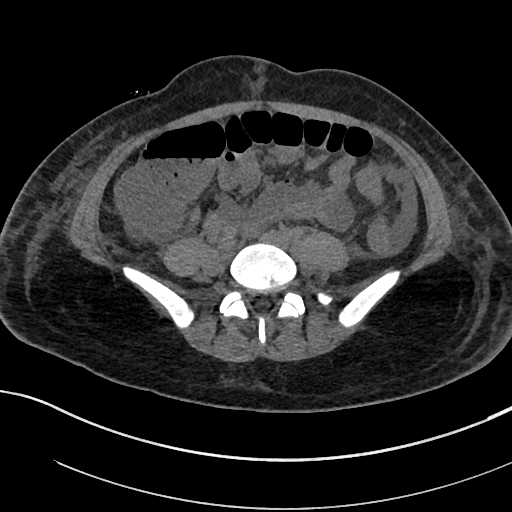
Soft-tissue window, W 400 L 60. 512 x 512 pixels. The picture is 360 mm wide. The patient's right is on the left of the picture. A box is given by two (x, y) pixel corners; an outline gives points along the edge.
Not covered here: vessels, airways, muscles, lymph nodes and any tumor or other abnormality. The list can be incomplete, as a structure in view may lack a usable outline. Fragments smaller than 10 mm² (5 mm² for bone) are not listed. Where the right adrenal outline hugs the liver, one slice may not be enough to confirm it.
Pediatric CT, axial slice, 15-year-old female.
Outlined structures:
[{"structure": "small intestine", "location": ["outline (256, 109) (359, 126) (372, 133) (372, 150) (358, 158) (350, 169) (346, 200) (332, 212) (331, 217) (320, 220) (282, 219) (233, 251) (216, 249) (192, 237) (180, 238) (178, 233) (192, 208) (197, 206) (202, 212) (208, 212) (219, 205) (214, 195) (220, 191) (217, 175) (227, 147) (226, 120) (239, 112) with a hole (335, 153) (342, 155) (329, 166) (331, 183) (324, 188) (314, 179) (301, 186) (290, 178) (283, 178) (275, 184) (271, 176) (261, 172) (262, 167) (282, 165) (295, 159) (301, 160) (303, 169) (309, 171) with a hole (262, 177) (265, 187) (248, 208) (239, 205) (226, 193) (239, 185) (243, 198)"], "area": "about 73.0 cm² on this slice"},
{"structure": "large intestine", "location": ["outline (209, 120) (222, 124) (225, 149) (209, 183) (191, 204) (179, 229) (164, 237) (146, 237) (132, 232) (122, 221) (114, 201) (113, 192) (118, 178) (138, 158) (142, 146) (154, 136)", "(355, 161)-(391, 203)", "(367, 216)-(393, 253)"], "area": "about 51.9 cm² on this slice"},
{"structure": "skeleton", "location": ["outline (124, 268) (130, 268) (146, 275) (165, 286) (181, 298) (186, 304) (187, 308) (193, 314) (190, 322) (184, 327) (179, 326) (174, 321) (167, 308) (147, 290) (130, 279) (125, 274)", "(220, 292)-(247, 318)", "(230, 244)-(295, 291)", "(258, 318)-(265, 342)", "(278, 293)-(304, 317)", "(318, 294)-(330, 304)", "outline (396, 271) (398, 272) (398, 275) (395, 282) (358, 321) (349, 326) (344, 325) (340, 321) (340, 314) (359, 293) (386, 274)"]},
{"structure": "outer skin contour", "location": ["outline (230, 54) (261, 58) (290, 70) (333, 68) (368, 78) (416, 110) (477, 173) (511, 223) (511, 339) (486, 365) (442, 387) (393, 401) (315, 413) (264, 413) (179, 401) (115, 383) (21, 341) (1, 324) (1, 223) (38, 165) (73, 132) (107, 110) (140, 95) (161, 90) (177, 74) (197, 62)"]}]